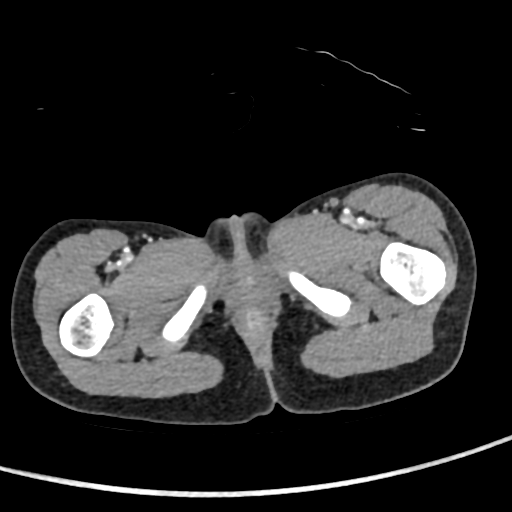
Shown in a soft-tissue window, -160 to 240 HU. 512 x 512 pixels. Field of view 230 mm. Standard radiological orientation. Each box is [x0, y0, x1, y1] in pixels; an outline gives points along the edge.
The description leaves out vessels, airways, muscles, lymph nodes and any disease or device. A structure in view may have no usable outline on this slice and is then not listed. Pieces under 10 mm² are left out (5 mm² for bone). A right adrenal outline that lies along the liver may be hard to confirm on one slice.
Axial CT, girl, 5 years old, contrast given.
On this slice:
[{"structure": "rectum", "location": ["[244, 303, 263, 337]"]},
{"structure": "right proximal femur", "location": ["[59, 294, 112, 355]"]},
{"structure": "left proximal femur", "location": ["outline 395,242 430,252 443,265 445,276 442,284 435,293 422,303 416,303 406,298 380,273 382,255 386,248"]},
{"structure": "other bones", "location": ["outline 199,286 204,289 205,297 190,325 183,335 178,339 174,341 167,339 163,334 165,326 182,307 192,292", "outline 293,272 302,275 321,288 334,290 346,296 350,303 347,311 342,315 331,315 320,309 292,284 290,280 290,275"]},
{"structure": "skin surface", "location": ["outline 389,173 417,176 440,190 465,222 475,254 475,293 465,342 453,368 431,386 408,397 361,410 325,414 276,411 236,425 184,426 116,419 68,409 39,393 20,370 14,354 10,323 14,285 27,252 52,226 66,220 87,218 155,222 196,231 235,214 277,216 328,190"]}]